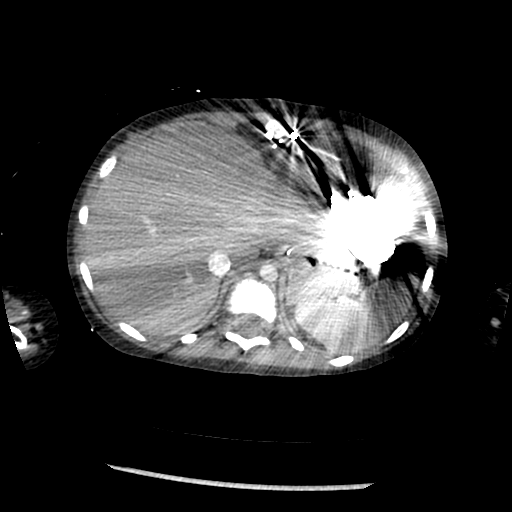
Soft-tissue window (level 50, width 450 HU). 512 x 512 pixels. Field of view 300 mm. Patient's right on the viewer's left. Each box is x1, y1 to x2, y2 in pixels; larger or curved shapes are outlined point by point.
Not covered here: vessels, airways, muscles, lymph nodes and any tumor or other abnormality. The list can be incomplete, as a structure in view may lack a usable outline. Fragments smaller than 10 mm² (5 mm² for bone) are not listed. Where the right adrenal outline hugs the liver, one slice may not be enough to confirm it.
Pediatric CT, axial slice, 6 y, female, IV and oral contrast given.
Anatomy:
- Spinal canal: outline [245, 313, 254, 313, 263, 320, 264, 328, 261, 332, 253, 336, 246, 336, 240, 334, 236, 330, 235, 324, 238, 317, 241, 314]
- Esophagus: outline [288, 245, 293, 245, 298, 250, 299, 254, 297, 258, 291, 262, 282, 262, 276, 257, 277, 252, 281, 248]
- Liver: outline [209, 126, 229, 128, 245, 135, 280, 174, 327, 214, 337, 239, 350, 251, 356, 265, 350, 266, 295, 243, 259, 252, 235, 262, 227, 270, 219, 282, 212, 307, 195, 325, 177, 335, 151, 336, 110, 313, 95, 290, 82, 247, 90, 202, 122, 155, 138, 140, 161, 131]
- Spleen: outline [416, 268, 420, 270, 420, 279, 407, 312, 387, 336, 361, 351, 343, 354, 329, 351, 294, 317, 293, 307, 313, 295, 336, 299, 356, 298, 370, 284]
- Stomach: outline [302, 254, 311, 254, 357, 271, 361, 275, 359, 291, 357, 293, 339, 293, 335, 296, 311, 293, 293, 303, 285, 304, 288, 288, 287, 266, 298, 261]
- Skeleton: x1=11 y1=326 x2=26 y2=349; x1=79 y1=206 x2=87 y2=224; x1=80 y1=262 x2=92 y2=289; x1=99 y1=157 x2=115 y2=177; x1=119 y1=322 x2=144 y2=340; x1=181 y1=333 x2=196 y2=343; outline [227, 331, 236, 333, 246, 339, 255, 336, 265, 337, 267, 338, 269, 343, 267, 345, 254, 345, 245, 350, 235, 341, 232, 341, 226, 337, 225, 333]; outline [247, 278, 251, 278, 267, 285, 272, 291, 275, 298, 274, 307, 276, 309, 276, 314, 270, 323, 257, 314, 243, 312, 233, 313, 229, 309, 231, 305, 229, 303, 230, 297, 235, 289, 235, 286]; x1=288 y1=337 x2=303 y2=351; x1=329 y1=355 x2=353 y2=366; x1=387 y1=322 x2=407 y2=342; x1=422 y1=268 x2=432 y2=291; x1=426 y1=214 x2=434 y2=236
- Outer skin contour: outline [12, 286, 22, 286, 38, 292, 51, 305, 57, 319, 55, 346, 51, 354, 37, 365, 31, 365, 23, 359, 12, 334, 8, 314, 1, 299, 1, 294]; outline [204, 98, 276, 98, 344, 110, 382, 124, 413, 149, 437, 193, 448, 253, 437, 308, 409, 347, 382, 363, 358, 371, 278, 377, 208, 371, 138, 357, 113, 347, 94, 330, 76, 296, 66, 258, 66, 230, 78, 189, 96, 155, 121, 128, 150, 112]; outline [496, 292, 505, 293, 507, 296, 507, 302, 501, 319, 501, 328, 498, 337, 494, 345, 495, 346, 490, 353, 486, 350, 481, 341, 479, 335, 479, 320, 482, 307, 486, 301]